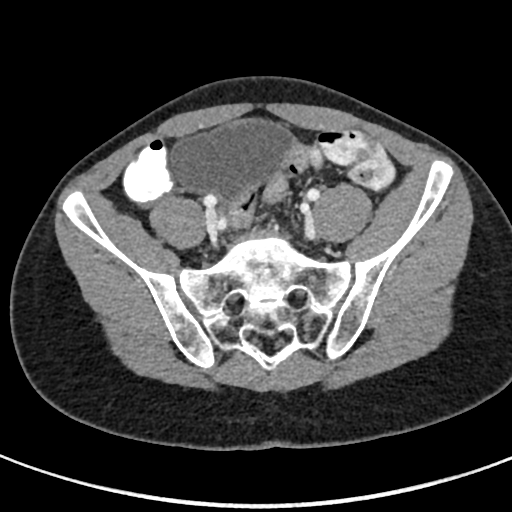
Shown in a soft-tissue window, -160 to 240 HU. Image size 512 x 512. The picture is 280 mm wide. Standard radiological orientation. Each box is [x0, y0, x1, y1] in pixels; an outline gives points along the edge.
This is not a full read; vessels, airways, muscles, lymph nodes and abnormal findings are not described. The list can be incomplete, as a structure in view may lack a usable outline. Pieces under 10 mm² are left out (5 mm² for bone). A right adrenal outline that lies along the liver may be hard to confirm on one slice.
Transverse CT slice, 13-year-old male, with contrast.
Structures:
The large intestine is at outline 159,136 165,141 167,167 177,183 177,187 169,196 152,208 142,210 128,199 122,189 124,172 133,157 149,142; outline 329,129 358,129 369,134 389,155 395,168 395,179 385,188 374,191 346,178 347,165 336,165 327,160 316,171 294,176 289,181 290,194 284,201 274,205 260,202 257,205 256,222 251,229 233,229 228,218 228,207 282,167 299,139 312,145 321,131. The urinary bladder is at outline 248,118 272,120 288,129 294,137 288,156 267,177 228,204 212,193 188,188 176,177 170,163 171,150 176,142. The bones are at outline 77,191 117,249 139,267 174,279 182,303 207,337 205,316 183,290 180,274 183,270 204,270 214,266 242,242 277,238 297,253 317,262 347,262 350,267 347,287 330,308 330,321 320,342 315,347 294,350 274,370 264,367 239,348 227,350 211,341 213,363 203,367 189,359 176,344 143,278 79,228 64,211 65,200 with a hole 295,287 304,289 314,311 328,315 321,333 311,344 303,345 297,340 294,327 297,318 282,299 with a hole 234,291 242,293 250,303 246,326 229,341 214,332 211,323 216,320 223,322 226,316 223,313 224,298 with a hole 253,330 275,340 290,335 294,339 269,358 245,341; outline 435,161 442,161 452,169 441,199 422,226 391,261 361,331 343,353 331,358 327,351 328,340 338,313 355,283 356,262 381,254 402,236 420,204 430,169. Skin surface: outline 238,76 288,76 328,86 430,134 473,167 510,214 509,389 474,409 408,433 338,447 270,448 261,451 199,451 125,439 63,415 36,392 18,360 8,308 18,256 50,193 79,160 145,114 193,88.